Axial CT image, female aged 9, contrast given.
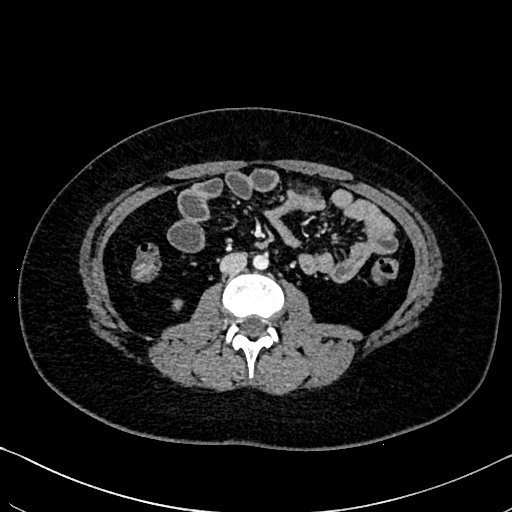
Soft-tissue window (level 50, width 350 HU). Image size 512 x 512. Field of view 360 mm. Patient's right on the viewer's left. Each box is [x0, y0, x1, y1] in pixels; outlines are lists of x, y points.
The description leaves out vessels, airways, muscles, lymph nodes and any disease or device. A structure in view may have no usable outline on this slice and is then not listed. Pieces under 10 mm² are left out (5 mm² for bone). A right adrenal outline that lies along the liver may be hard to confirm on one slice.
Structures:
Spinal canal at [241, 318, 264, 337]. The small intestine is at outline 215,178 222,180 222,190 217,197 206,201 209,217 200,224 204,237 203,247 196,252 185,252 177,249 168,242 166,232 183,216 178,208 178,194 188,186; [224, 168, 279, 199]; outline 296,180 303,181 317,187 323,193 325,198 325,207 320,210 296,209 280,216 279,218 281,222 301,242 298,247 291,248 284,243 277,229 264,214 264,211 277,208 284,204 288,199 288,190 294,186; outline 340,187 367,200 386,215 395,225 395,234 399,242 399,247 392,253 371,252 355,276 345,283 339,283 322,272 309,275 301,268 298,260 302,252 311,256 328,252 335,264 342,263 350,258 351,247 355,242 366,240 365,223 361,219 343,214 331,199 334,191. Large intestine at [130, 241, 161, 283]; [371, 257, 398, 286]. Right kidney: [171, 298, 183, 312]. Skeleton: [223, 274, 283, 317]; outline 233,325 237,328 237,330 233,334 231,338 232,339 237,335 242,335 249,341 255,342 261,337 266,335 268,336 270,334 267,330 270,327 276,333 277,340 273,341 269,347 262,346 259,349 253,362 253,375 251,377 249,375 248,361 244,350 241,347 235,349 232,345 232,341 228,341 226,339 228,331. The outer skin contour is at outline 246,106 325,116 374,132 424,163 473,213 497,262 501,305 495,347 487,373 477,390 455,410 412,431 342,449 291,451 253,445 200,445 152,439 108,425 66,401 40,376 22,336 18,284 32,234 52,200 89,162 136,132 196,112.